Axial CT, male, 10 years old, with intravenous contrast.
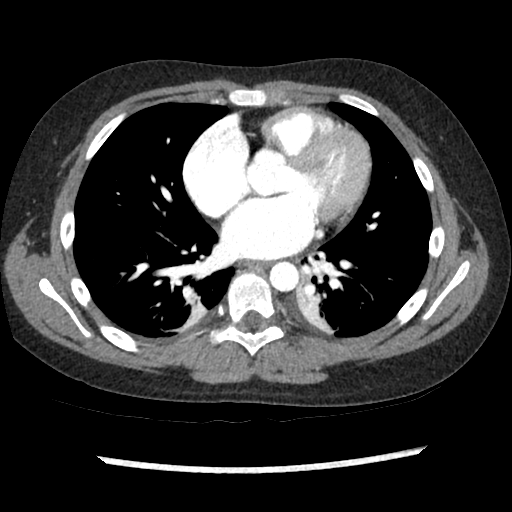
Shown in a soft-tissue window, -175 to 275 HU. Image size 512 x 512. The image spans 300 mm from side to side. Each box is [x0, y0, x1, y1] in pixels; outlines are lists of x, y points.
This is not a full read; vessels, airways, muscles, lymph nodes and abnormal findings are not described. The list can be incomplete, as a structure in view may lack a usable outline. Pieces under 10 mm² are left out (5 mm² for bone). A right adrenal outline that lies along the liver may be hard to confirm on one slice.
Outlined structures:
Right lung: outline 167,103 209,104 224,106 227,111 198,135 181,165 185,193 217,239 207,254 200,253 191,263 151,269 152,285 159,286 165,281 171,293 176,287 180,288 183,305 189,312 180,325 166,329 160,327 158,335 150,336 122,327 93,299 74,257 74,206 92,159 110,135 133,114 with a hole 160,184 172,194 171,203 159,191 with a hole 194,243 197,252 187,255 179,252 with a hole 140,261 152,267 127,282 134,270 133,265; outline 229,268 233,270 233,273 229,277 229,282 223,295 214,305 208,307 203,303 202,296 197,291 194,285 215,272 220,270 226,270
Heart: outline 266,105 308,105 331,110 356,129 368,144 371,172 359,206 334,236 302,253 257,259 236,255 222,243 217,231 190,198 184,185 182,166 193,144 213,123 238,110
Spinal canal: outline 248,310 255,310 261,314 262,324 259,328 250,330 244,328 241,325 240,321 242,315
Esophagus: [240, 260, 275, 268]
Left lung: outline 334,103 352,106 374,116 395,137 409,157 425,191 431,215 427,264 417,286 388,321 359,335 340,335 340,326 330,323 323,307 328,292 342,292 343,279 354,280 348,272 358,270 359,266 344,257 334,262 322,247 335,238 360,209 372,182 374,159 366,136 331,107 with a hole 377,209 382,212 377,219 378,226 366,233 365,223 with a hole 359,282 361,282 373,294 373,301 360,286
Skeleton: outline 43,278 45,278 51,284 55,292 69,306 81,325 89,332 89,336 83,334 69,313 59,302 46,295 40,289 39,282; outline 69,212 73,215 73,238 71,243 66,248 64,247 61,241 60,225 63,217; outline 74,278 79,279 84,284 89,293 89,299 85,305 81,304 73,294 71,289 71,281; outline 122,114 123,117 121,120 97,150 89,158 87,158 86,153 88,148 97,134 106,124; outline 102,326 113,327 127,334 133,340 136,351 123,349 111,342 102,333; outline 230,326 233,326 237,330 245,334 255,334 262,332 269,327 275,326 282,331 283,335 281,337 268,341 260,346 252,354 242,344 237,341 225,339 219,342 216,341 211,334 212,332 221,332; outline 250,273 259,276 267,284 270,292 273,313 268,317 265,317 258,311 249,309 238,321 235,322 230,315 228,294 233,283 239,277; outline 236,90 259,90 264,94 265,99 261,104 241,105 235,103 230,98 231,93; outline 343,95 354,96 367,102 375,109 377,114 370,113 364,109 346,102 341,98 341,96; outline 422,289 426,291 426,295 422,304 408,320 402,323 398,317 399,311 414,294; outline 417,158 420,159 429,170 433,182 433,188 431,190 427,189 423,185 416,171 414,166 414,160; outline 466,261 469,263 469,267 463,279 445,295 431,315 424,319 424,315 451,281 459,267; outline 438,227 440,227 443,230 444,243 440,253 437,256 434,256 429,251 429,242 433,230
Outer skin contour: outline 321,58 378,62 396,68 424,85 462,125 493,180 510,228 510,291 489,334 457,371 419,393 353,407 188,403 144,399 98,389 55,370 21,345 14,335 1,297 1,213 30,136 41,118 62,96 100,72 137,61 185,60 227,66 270,66